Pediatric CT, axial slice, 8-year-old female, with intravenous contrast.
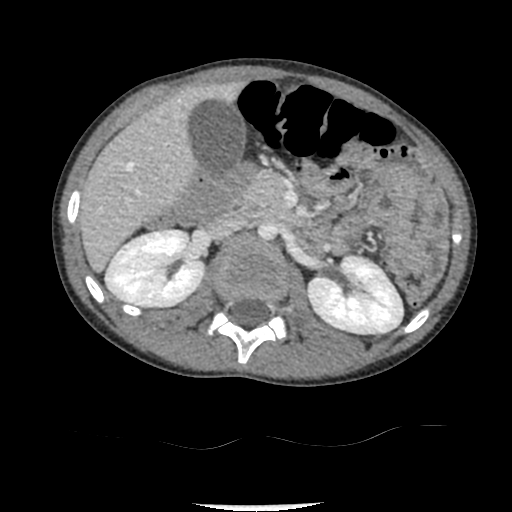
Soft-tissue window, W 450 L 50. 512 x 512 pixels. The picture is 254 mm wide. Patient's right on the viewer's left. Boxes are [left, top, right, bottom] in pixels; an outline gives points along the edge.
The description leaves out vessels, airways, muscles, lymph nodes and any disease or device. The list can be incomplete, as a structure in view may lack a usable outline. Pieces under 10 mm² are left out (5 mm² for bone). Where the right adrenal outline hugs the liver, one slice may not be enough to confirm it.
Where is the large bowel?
Outline 244,161 254,162 258,169 245,189 231,201 227,212 190,227 172,226 149,230 142,227 144,220 163,214 174,205 196,167 212,180 217,181 226,178; outline 257,78 295,80 318,86 386,117 395,124 397,136 392,143 383,146 369,145 353,137 343,145 337,157 330,159 316,156 297,158 269,148 236,105 240,90; outline 394,275 414,281 418,281 420,278 423,278 434,283 437,287 427,301 422,306 415,309 409,305 406,300 406,295 393,280 392,277.
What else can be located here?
- Liver: outline 240,81 245,83 232,100 206,95 188,108 186,138 195,165 182,189 168,209 141,220 108,257 103,269 95,273 84,253 79,209 87,173 101,150 130,123 177,92 207,84
- Right kidney: outline 163,229 182,230 190,238 187,254 169,266 166,277 169,279 189,259 201,260 205,270 198,286 184,300 167,307 141,307 120,300 111,293 104,281 111,258 129,240
- Gallbladder: outline 208,97 220,98 231,103 239,112 245,127 241,158 237,165 220,179 211,177 196,163 188,137 188,114 196,103
- Vertebral canal: [229, 297, 270, 326]
- Duodenum: [232, 194, 266, 217]; [291, 217, 331, 257]
- Pancreas: outline 262,169 275,172 282,178 285,185 285,193 282,200 286,208 292,214 289,218 284,219 280,217 272,210 250,198 247,194 249,185 257,173
- Small bowel: outline 352,139 372,147 407,142 432,169 450,216 448,261 438,282 423,276 416,279 407,277 389,269 380,257 384,235 374,226 365,231 353,251 339,256 331,253 332,224 323,215 331,202 327,198 312,197 304,190 296,176 295,165 297,160 311,159 324,168 339,157
- Left kidney: outline 348,255 363,256 374,262 401,297 403,318 391,331 377,335 342,331 328,324 312,308 307,284 314,277 334,280 344,293 351,289 348,286 349,280 339,269 341,259
- Bone: [67, 191, 79, 222]; [86, 276, 103, 302]; [123, 305, 139, 315]; outline 219,313 222,313 229,322 248,333 256,328 267,325 273,318 279,317 283,322 285,335 281,338 276,337 274,340 264,340 252,351 245,363 241,363 238,361 237,345 229,336 220,333 217,328 214,329 210,334 208,332 215,316; [404, 310, 428, 332]
- Body surface (skin): outline 235,58 292,60 353,78 373,88 422,123 459,166 471,192 476,215 476,248 469,281 455,311 441,330 397,365 352,381 310,386 280,385 242,377 181,375 150,365 111,343 88,324 68,296 54,255 52,206 62,170 79,138 103,110 138,84 202,64